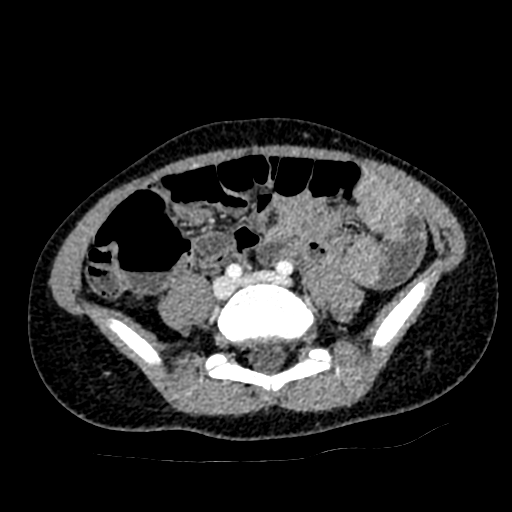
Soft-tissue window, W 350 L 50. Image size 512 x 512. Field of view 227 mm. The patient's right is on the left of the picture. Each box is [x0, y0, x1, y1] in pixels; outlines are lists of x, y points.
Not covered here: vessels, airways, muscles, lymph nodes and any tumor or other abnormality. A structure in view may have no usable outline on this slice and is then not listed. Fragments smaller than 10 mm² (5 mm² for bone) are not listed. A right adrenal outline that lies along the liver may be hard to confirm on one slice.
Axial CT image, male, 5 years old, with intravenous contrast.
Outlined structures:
[{"structure": "small intestine", "location": ["outline 244,153 349,158 377,172 414,205 427,226 425,252 414,274 399,287 374,290 322,264 300,271 293,262 280,259 263,267 254,253 263,236 248,222 219,211 196,224 175,213 157,181 162,174", "outline 212,232 226,232 232,236 230,251 237,260 228,265 219,275 204,276 188,272 185,269 185,263 192,248 194,238 198,235"]},
{"structure": "large intestine", "location": ["outline 148,183 161,189 173,217 184,233 191,237 191,246 181,269 159,294 127,289 113,299 103,299 92,291 84,277 90,240 122,198", "outline 241,223 244,223 253,229 261,237 258,244 249,251 248,258 246,260 238,258 232,251 234,237 230,230"]},
{"structure": "bones", "location": ["outline 112,320 117,320 121,322 147,342 157,354 159,361 150,363 140,356 110,327", "outline 314,349 322,349 327,352 329,356 329,367 309,376 289,380 276,390 271,387 266,389 261,385 248,382 215,378 209,374 209,370 206,367 206,362 211,356 220,354 230,364 235,364 267,376 273,376 310,359 309,353", "outline 257,284 274,284 292,293 311,312 312,322 295,337 259,335 242,340 228,339 218,325 222,310 240,290", "outline 420,282 423,282 425,284 423,291 424,293 402,325 384,345 374,344 374,337 382,322 389,313"]},
{"structure": "skin surface", "location": ["outline 268,117 322,124 380,148 429,174 468,206 487,238 497,277 495,323 480,359 460,382 425,405 312,435 234,441 184,431 119,431 78,417 46,387 30,350 27,321 30,285 46,243 87,197 169,139 213,122"]}]